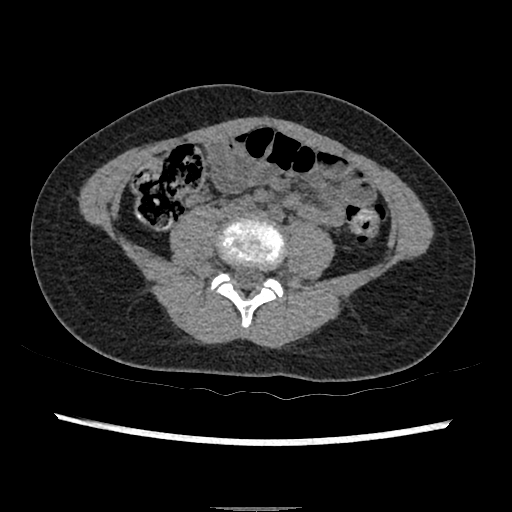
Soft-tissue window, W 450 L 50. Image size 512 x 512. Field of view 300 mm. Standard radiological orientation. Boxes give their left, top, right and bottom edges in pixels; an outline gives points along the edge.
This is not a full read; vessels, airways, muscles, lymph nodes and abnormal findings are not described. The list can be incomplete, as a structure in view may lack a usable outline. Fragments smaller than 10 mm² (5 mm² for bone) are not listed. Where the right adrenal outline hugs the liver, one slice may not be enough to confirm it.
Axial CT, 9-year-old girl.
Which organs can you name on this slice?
Large intestine and small intestine.
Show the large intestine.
Outline (181, 142) (192, 142) (200, 150) (205, 165) (205, 179) (198, 189) (185, 198) (184, 211) (176, 223) (167, 229) (153, 229) (144, 224) (135, 213) (132, 177) (148, 158) (161, 155); left=344, top=202, right=387, bottom=243.
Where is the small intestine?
Outline (261, 126) (277, 128) (307, 144) (343, 156) (369, 175) (375, 186) (375, 199) (366, 205) (346, 202) (342, 210) (343, 222) (331, 225) (300, 217) (282, 204) (280, 194) (270, 202) (247, 201) (244, 196) (249, 196) (256, 185) (237, 194) (218, 190) (210, 176) (205, 144).
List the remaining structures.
Skeleton: outline (220, 274) (226, 274) (228, 276) (228, 282) (232, 285) (233, 289) (244, 301) (250, 300) (257, 295) (264, 287) (264, 283) (269, 279) (275, 280) (280, 285) (282, 289) (282, 294) (280, 297) (276, 294) (274, 299) (264, 302) (256, 307) (252, 312) (249, 324) (245, 327) (242, 325) (242, 315) (237, 306) (228, 297) (222, 295) (217, 291) (216, 287) (213, 289) (211, 288) (212, 281); left=223, top=221, right=283, bottom=261
Outer skin contour: outline (209, 84) (234, 84) (271, 92) (305, 90) (345, 100) (390, 127) (447, 184) (469, 225) (475, 268) (471, 291) (461, 315) (426, 357) (403, 371) (356, 382) (318, 383) (283, 376) (238, 377) (151, 371) (124, 365) (101, 355) (82, 343) (60, 322) (40, 288) (30, 247) (34, 207) (49, 175) (77, 145) (125, 114) (172, 92)